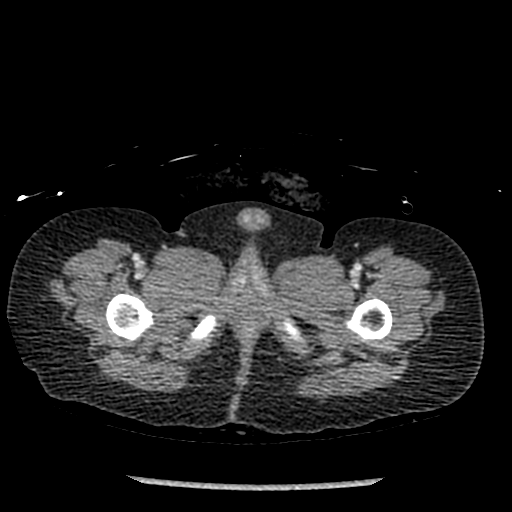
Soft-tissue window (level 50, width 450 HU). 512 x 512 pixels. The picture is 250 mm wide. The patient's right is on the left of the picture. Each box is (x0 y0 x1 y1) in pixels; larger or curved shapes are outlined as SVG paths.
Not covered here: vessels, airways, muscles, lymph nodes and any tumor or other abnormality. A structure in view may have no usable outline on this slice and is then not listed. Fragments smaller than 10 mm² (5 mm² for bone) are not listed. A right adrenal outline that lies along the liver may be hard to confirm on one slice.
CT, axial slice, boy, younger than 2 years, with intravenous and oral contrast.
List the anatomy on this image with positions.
[{"structure": "rectum", "location": ["(235 321 259 342)"]},
{"structure": "upper right femur", "location": ["(106 293 153 339)"]},
{"structure": "upper left femur", "location": ["(348 298 392 339)"]},
{"structure": "remaining bones", "location": ["(191 315 215 339)", "(284 322 297 338)"]},
{"structure": "body surface (skin)", "location": ["outline M226 196L256 199L285 196L307 207L328 230L362 218L387 217L425 224L446 234L468 258L481 297L483 352L469 387L456 400L438 409L349 429L291 435L155 427L49 394L20 353L7 309L14 264L30 236L60 214L91 207L131 208L171 226L196 207Z"]}]